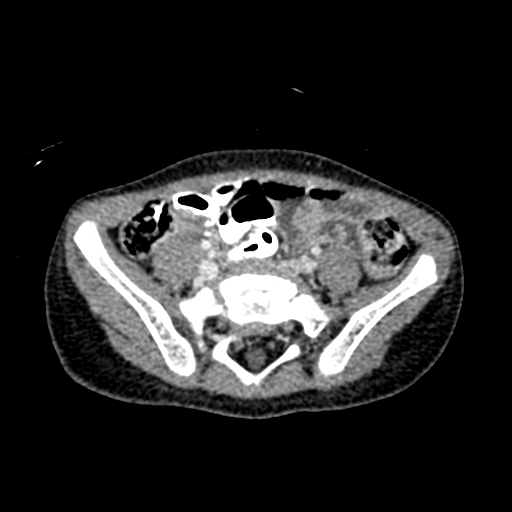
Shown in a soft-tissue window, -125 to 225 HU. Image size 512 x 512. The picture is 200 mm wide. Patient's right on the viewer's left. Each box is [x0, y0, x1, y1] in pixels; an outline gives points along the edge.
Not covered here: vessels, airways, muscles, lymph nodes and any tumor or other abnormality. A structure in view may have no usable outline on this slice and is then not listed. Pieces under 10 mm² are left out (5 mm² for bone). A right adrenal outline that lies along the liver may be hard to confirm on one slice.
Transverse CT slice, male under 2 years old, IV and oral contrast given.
Anatomy:
The large intestine is at outline 162,192 167,193 176,211 185,219 185,226 178,234 159,244 147,259 142,261 133,259 120,247 118,240 120,224 143,200; outline 369,216 389,216 393,218 403,230 409,244 410,253 407,260 394,275 385,279 369,278 364,268 365,244 360,227 362,221. Small intestine at outline 246,175 335,188 385,213 366,215 360,220 361,259 326,244 312,245 294,257 287,233 278,227 279,249 275,255 247,259 235,268 227,268 218,261 210,242 186,232 188,220 176,208 171,195 180,191 203,191. The bones are at outline 86,221 94,223 104,249 118,269 164,309 176,332 189,344 195,363 190,374 181,375 170,368 136,309 83,254 74,236; outline 207,288 211,290 215,303 222,307 225,314 220,312 216,314 206,315 202,320 201,332 197,333 192,323 182,313 180,309 180,303 193,298 202,289; outline 229,337 232,338 227,344 226,354 244,370 254,376 260,374 275,362 285,353 290,346 294,344 296,345 298,348 298,353 293,357 274,366 257,383 252,382 246,384 230,367 225,363 214,358 213,356 214,348 220,340; outline 246,273 277,276 295,284 297,290 295,297 308,295 323,311 327,318 323,327 312,337 305,332 303,324 297,319 290,318 277,323 255,320 241,324 231,320 227,315 228,307 220,292 219,284 232,276; outline 422,255 428,255 432,258 435,265 435,281 388,310 359,341 341,370 329,374 323,373 319,367 320,356 343,330 354,313 395,289 409,275. The skin surface is at outline 253,147 297,149 331,158 425,202 447,220 461,252 463,298 453,333 437,361 411,386 385,399 342,410 264,419 130,404 94,393 74,381 54,351 44,307 48,259 69,209 88,194 134,180 189,156.